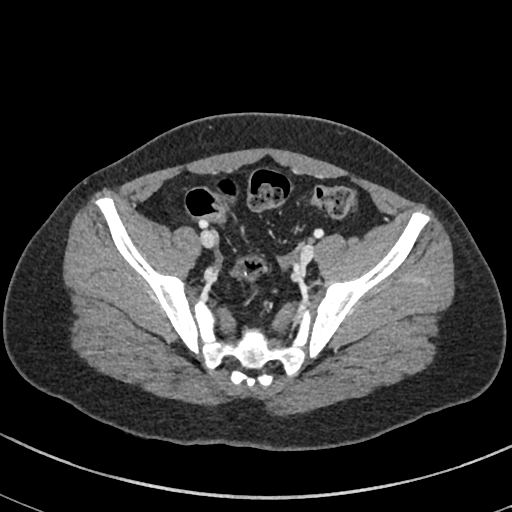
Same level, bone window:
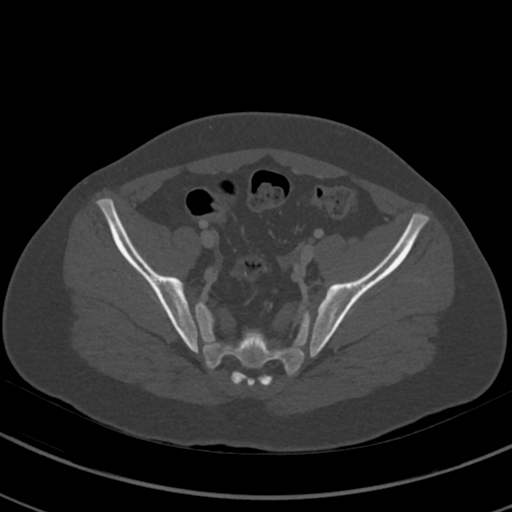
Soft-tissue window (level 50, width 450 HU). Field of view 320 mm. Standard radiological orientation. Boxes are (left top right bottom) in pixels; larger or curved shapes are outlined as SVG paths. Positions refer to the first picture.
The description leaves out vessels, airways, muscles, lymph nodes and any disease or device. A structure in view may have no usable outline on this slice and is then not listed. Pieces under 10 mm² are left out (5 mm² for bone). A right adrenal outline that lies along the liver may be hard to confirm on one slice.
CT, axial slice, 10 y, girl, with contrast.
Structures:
[{"structure": "large intestine", "location": ["(183 175 239 225)", "(231 254 268 282)", "(245 166 291 212)", "(310 183 358 220)"]},
{"structure": "gonads (ovaries)", "location": ["(213 248 223 269)", "(275 251 297 270)"]},
{"structure": "bones", "location": ["outline M106 197L113 201L127 235L151 268L162 275L175 276L182 282L183 292L197 330L198 351L196 353L187 346L176 331L161 304L157 301V296L150 285L116 247L105 216L96 203L97 200Z", "outline M207 284L209 286L203 303L213 318L214 340L222 347L227 345L235 348L246 333L251 331L261 334L266 342V347L270 351L291 348L300 330L303 313L307 311L310 321L305 343L298 347L304 353L298 369L289 375L283 362L276 358L269 359L260 366L250 367L244 365L232 354L223 355L217 365L213 368L208 367L202 350L205 342L200 334L195 316V306L202 299Z", "(231 371 254 386)", "(258 375 272 385)", "outline M416 212L426 215L429 219L419 231L404 260L357 300L350 308L352 311L346 314L324 346L311 357L310 341L318 314L317 309L325 297L327 289L335 282L359 278L375 267L394 246L412 214Z"]},
{"structure": "skin surface", "location": ["outline M237 112L313 116L355 128L397 155L453 207L493 275L507 324L508 336L501 364L483 392L465 403L374 439L312 453H273L229 445L178 446L135 437L108 427L45 393L18 372L1 342V304L20 256L65 196L94 172L176 126L207 116Z"]}]